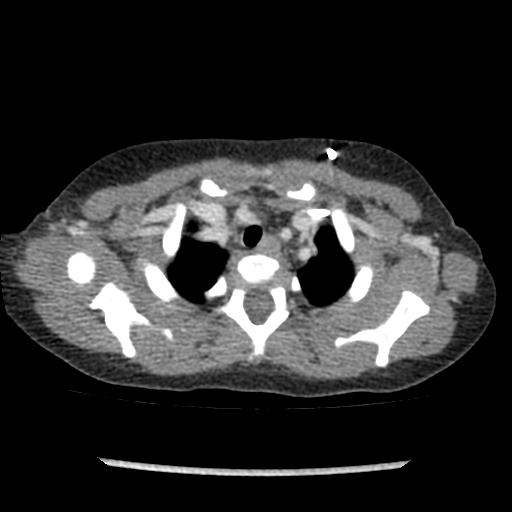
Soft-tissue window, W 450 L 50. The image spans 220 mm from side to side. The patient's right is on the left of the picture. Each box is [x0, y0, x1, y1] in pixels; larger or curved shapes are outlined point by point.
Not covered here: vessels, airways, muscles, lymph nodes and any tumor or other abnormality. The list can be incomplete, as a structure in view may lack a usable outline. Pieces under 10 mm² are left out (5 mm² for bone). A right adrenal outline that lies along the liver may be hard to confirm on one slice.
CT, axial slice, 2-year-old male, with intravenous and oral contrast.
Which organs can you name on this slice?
Right lung, spinal canal, esophagus and left lung.
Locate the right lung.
Outline 188,240 202,244 211,244 223,251 226,255 223,266 216,275 215,280 201,292 199,299 192,299 183,295 176,288 170,277 170,272 177,261 178,254 183,244.
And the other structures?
Spinal canal: outline 255,288 266,290 273,300 273,307 271,311 266,319 261,323 254,323 250,319 244,307 244,300 246,294
Esophagus: [257, 235, 281, 253]
Left lung: outline 323,229 332,231 337,245 350,266 351,280 343,292 334,299 326,303 314,303 302,288 299,274 303,270 307,270 311,261 318,256 320,251 316,238
Bones: outline 78,252 82,252 89,256 92,259 95,266 92,278 88,282 82,284 74,281 68,275 68,261 74,254; outline 108,283 112,283 124,292 135,310 143,316 149,324 133,323 129,326 129,339 135,350 135,354 130,357 123,352 120,342 106,325 104,312 100,308 92,308 89,305; outline 147,264 156,266 161,271 176,294 175,297 167,301 164,301 152,291 148,284 144,271 144,268; outline 177,204 181,204 185,207 185,214 181,226 178,246 172,255 168,255 163,248 164,231 170,226 174,218 176,210 175,206; [201, 179, 226, 196]; [207, 277, 226, 296]; outline 279,286 284,289 285,308 288,312 287,317 266,338 263,346 263,352 255,354 252,339 240,325 221,308 228,303 235,289 241,289 244,292 242,306 248,319 255,325 263,324 275,310 274,299 270,291; outline 258,254 276,260 279,266 270,278 253,283 244,279 237,268 238,263 244,257; [287, 183, 314, 200]; [293, 279, 299, 289]; outline 335,209 339,209 345,214 351,229 354,238 354,245 350,251 345,249 338,237 331,213; outline 404,291 410,291 418,296 428,306 429,310 426,314 412,321 404,332 393,342 387,355 388,360 384,365 376,364 378,345 372,341 355,340 339,346 335,344 335,341 340,337 348,338 362,330 375,329 383,324 393,313; [349, 266, 372, 301]
Skin surface: outline 302,136 368,142 396,153 423,176 477,244 495,290 490,320 476,342 461,357 429,379 391,393 323,398 224,390 160,391 119,386 90,377 43,348 15,323 3,306 1,234 31,220 78,174 100,158 128,146 157,140